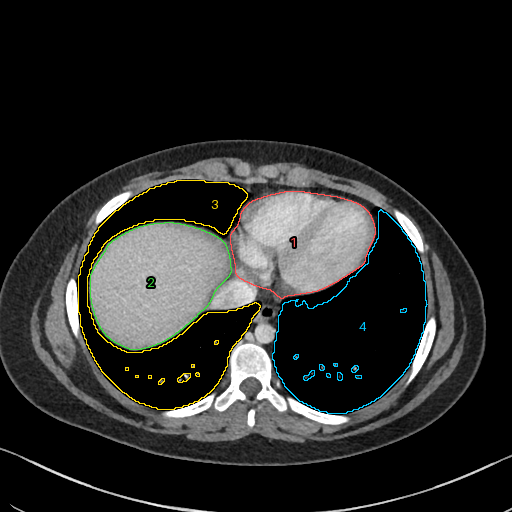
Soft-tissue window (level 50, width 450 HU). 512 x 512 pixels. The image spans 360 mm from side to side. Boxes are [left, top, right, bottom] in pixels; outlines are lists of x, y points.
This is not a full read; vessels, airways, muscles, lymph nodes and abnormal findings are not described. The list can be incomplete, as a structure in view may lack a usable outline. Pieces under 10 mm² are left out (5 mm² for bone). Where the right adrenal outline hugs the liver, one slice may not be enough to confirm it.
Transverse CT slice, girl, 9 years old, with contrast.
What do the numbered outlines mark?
1: heart
2: liver
3: right lung
4: left lung
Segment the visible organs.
[{"structure": "right lung", "location": ["outline 176,180 228,182 242,188 247,197 224,234 193,221 155,219 125,229 108,240 93,260 87,277 87,305 97,331 122,350 141,352 175,338 207,312 226,312 254,302 260,307 229,352 227,366 209,393 182,407 157,409 122,392 94,360 80,326 78,275 94,233 115,210 149,188 with a hole 184,373 190,376 179,382 177,379"]},
{"structure": "liver", "location": ["outline 164,222 193,226 220,238 229,253 231,272 216,289 208,305 182,329 155,345 129,349 111,340 100,328 91,304 90,274 112,240 139,226"]},
{"structure": "heart", "location": ["outline 284,191 337,196 363,206 375,227 364,263 322,289 283,298 239,278 235,273 230,234 241,211 252,200"]},
{"structure": "spinal canal", "location": ["[240, 377, 261, 394]"]},
{"structure": "esophagus", "location": ["[255, 304, 275, 323]"]},
{"structure": "left lung", "location": ["outline 380,209 401,227 419,257 427,304 423,332 409,366 380,397 346,413 319,411 299,401 276,372 272,353 278,315 284,302 298,299 295,302 297,306 304,300 312,308 335,296 346,285 349,278 368,262 368,254 378,237"]},
{"structure": "skeleton", "location": ["[66, 280, 78, 334]", "outline 127,192 129,193 128,197 120,205 100,221 96,221 96,217 99,211 110,200 116,196", "outline 212,395 213,398 210,405 197,413 183,417 168,416 166,414 167,412 185,408 195,404", "outline 243,344 254,344 260,347 267,355 270,364 269,385 284,400 285,409 279,410 266,397 258,399 257,395 262,389 262,384 252,375 243,379 239,384 239,389 245,396 244,399 237,398 221,411 215,407 217,398 231,383 231,358 233,352 238,346", "[247, 410, 254, 426]", "outline 289,399 294,400 317,412 341,416 344,417 346,420 337,424 326,424 318,422 292,409", "outline 396,212 405,216 414,225 422,241 422,250 420,250 416,246 403,228 396,216", "outline 431,319 433,319 435,323 435,332 431,346 421,367 415,375 409,380 413,371 413,363 424,334 426,325"]},
{"structure": "outer skin contour", "location": ["outline 210,140 270,140 343,154 397,183 436,218 475,273 483,296 487,330 485,350 477,373 466,391 446,412 407,437 348,457 297,465 226,465 166,457 125,445 52,417 18,390 0,360 1,280 39,224 69,194 116,166 167,148"]}]